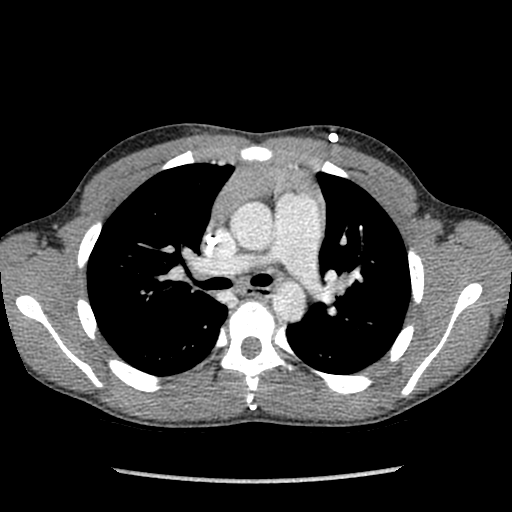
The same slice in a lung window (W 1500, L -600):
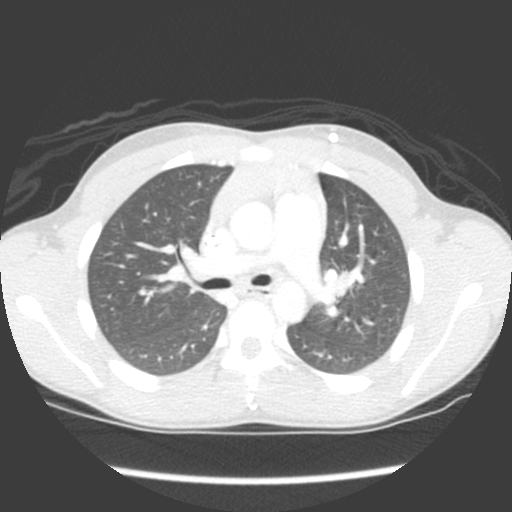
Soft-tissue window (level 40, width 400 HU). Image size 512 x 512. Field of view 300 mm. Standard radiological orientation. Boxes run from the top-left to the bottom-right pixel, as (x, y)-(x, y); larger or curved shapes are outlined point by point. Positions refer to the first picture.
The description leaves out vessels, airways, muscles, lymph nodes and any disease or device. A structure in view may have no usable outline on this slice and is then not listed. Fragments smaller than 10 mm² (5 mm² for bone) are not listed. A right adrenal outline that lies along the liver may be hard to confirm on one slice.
Pediatric CT, axial slice, male aged 12, IV and oral contrast given.
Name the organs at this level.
Spinal canal, right lung, left lung, thymus and esophagus.
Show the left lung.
Outline (320, 173) (348, 180) (377, 203) (401, 238) (409, 273) (409, 299) (393, 341) (375, 360) (348, 373) (322, 371) (308, 364) (294, 351) (286, 333) (288, 327) (300, 322) (314, 305) (322, 306) (328, 316) (336, 316) (339, 298) (356, 283) (364, 282) (362, 260) (365, 244) (361, 224) (357, 226) (358, 263) (352, 269) (339, 272) (332, 267) (323, 269) (320, 265) (328, 209) (318, 179) with a hole (346, 225) (348, 243) (341, 247) (337, 242).
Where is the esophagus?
Outline (243, 287) (270, 288) (272, 290) (272, 295) (269, 299) (245, 297) (240, 293).
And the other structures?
Spinal canal: outline (249, 336) (257, 338) (260, 342) (261, 350) (257, 355) (249, 356) (244, 354) (242, 351) (243, 340)
Right lung: outline (189, 164) (229, 166) (232, 169) (213, 198) (197, 249) (180, 240) (178, 246) (168, 243) (155, 247) (143, 241) (135, 243) (147, 250) (166, 254) (174, 254) (178, 250) (180, 258) (174, 265) (164, 273) (151, 276) (158, 282) (167, 283) (162, 292) (182, 282) (189, 287) (191, 294) (206, 294) (224, 306) (226, 313) (213, 345) (203, 358) (182, 371) (157, 375) (127, 361) (103, 334) (88, 292) (88, 263) (105, 224) (134, 192) (157, 174) with a hole (142, 287) (157, 290) (147, 302) (139, 294); (200, 279)-(229, 289)
Thymus: outline (244, 165) (282, 166) (305, 170) (314, 177) (323, 204) (321, 205) (314, 196) (305, 191) (286, 189) (249, 197) (227, 215) (223, 217) (217, 215) (213, 206) (221, 190) (234, 171)
Bones: outline (21, 296) (30, 296) (38, 303) (47, 321) (64, 346) (80, 361) (86, 364) (91, 369) (100, 385) (95, 384) (87, 374) (68, 357) (50, 331) (40, 321) (25, 315) (18, 308) (16, 300); outline (96, 225) (100, 227) (99, 234) (87, 258) (82, 264) (79, 264) (78, 251) (82, 240) (86, 233) (93, 226); outline (80, 301) (85, 302) (89, 306) (93, 314) (95, 326) (92, 336) (86, 333) (78, 315) (78, 303); outline (115, 360) (152, 376) (156, 388) (152, 391) (144, 391) (137, 389) (124, 382) (114, 373) (110, 366) (110, 364); (166, 152)-(192, 167); (218, 331)-(227, 345); outline (250, 302) (259, 304) (269, 313) (276, 330) (283, 329) (288, 346) (288, 349) (285, 349) (273, 340) (271, 341) (281, 362) (259, 372) (255, 376) (257, 385) (253, 389) (248, 386) (244, 373) (227, 368) (222, 364) (229, 349) (230, 319) (242, 305) with a hole (252, 335) (261, 342) (262, 348) (256, 357) (249, 360) (241, 354) (240, 345) (245, 337); outline (255, 146) (267, 149) (270, 152) (269, 157) (263, 160) (255, 158) (248, 159) (243, 157) (242, 152) (245, 149); outline (323, 373) (340, 376) (361, 376) (365, 378) (368, 381) (368, 383) (360, 391) (352, 393) (341, 393) (333, 390) (330, 387) (322, 376); (323, 162)-(344, 175); outline (407, 327) (410, 327) (412, 329) (411, 339) (403, 353) (397, 359) (394, 360) (392, 359) (392, 347) (400, 333); outline (470, 284) (478, 284) (481, 287) (481, 292) (479, 296) (474, 302) (466, 306) (457, 315) (452, 322) (449, 331) (445, 337) (445, 340) (439, 350) (420, 374) (413, 388) (408, 393) (404, 393) (403, 390) (414, 372) (436, 348) (446, 334) (458, 298) (462, 291); outline (411, 253) (419, 259) (423, 268) (423, 293) (419, 300) (415, 298) (412, 289) (410, 266) (408, 261) (408, 256)
Skin surface: outline (180, 123) (212, 124) (253, 132) (307, 125) (333, 125) (356, 130) (392, 149) (439, 199) (493, 221) (510, 235) (511, 282) (510, 299) (499, 331) (488, 350) (464, 376) (440, 393) (385, 421) (354, 427) (290, 427) (261, 422) (206, 428) (151, 427) (108, 415) (37, 380) (20, 355) (1, 300) (1, 235) (57, 209) (91, 166) (122, 140) (151, 128)